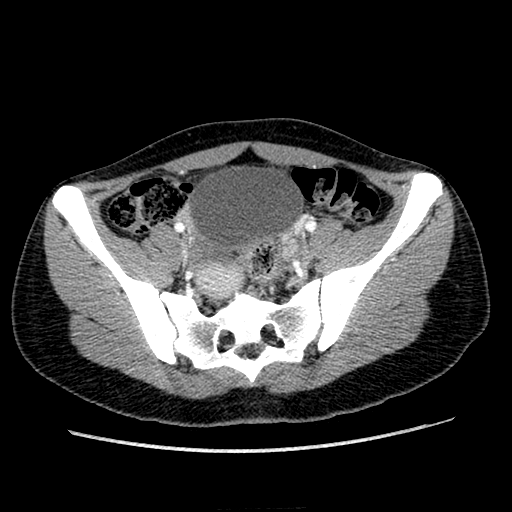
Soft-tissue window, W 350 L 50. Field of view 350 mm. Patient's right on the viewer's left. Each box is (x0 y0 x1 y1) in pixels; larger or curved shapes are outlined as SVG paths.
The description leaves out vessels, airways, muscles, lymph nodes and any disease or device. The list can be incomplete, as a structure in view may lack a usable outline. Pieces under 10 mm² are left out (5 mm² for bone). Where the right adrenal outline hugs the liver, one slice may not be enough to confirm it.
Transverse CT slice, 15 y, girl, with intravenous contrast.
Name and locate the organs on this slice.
Large bowel: outline M159 175H169L178 181H188L193 184V189L183 210L172 220L157 225L142 234L116 226L106 212L111 199L121 194L133 182Z; outline M268 240H275L280 245L279 265L274 276L269 281L264 284H259L248 275L244 263L239 258V252L242 248Z; outline M293 165L310 168L328 165L352 168L379 194V210L369 221L354 223L335 211L327 210L320 203L309 202L290 174V168Z
Bladder: outline M233 167L265 168L286 175L302 197L303 206L296 223L285 231L238 247H217L203 241L189 216L192 193L207 177Z
Gonad: outline M195 241L201 242L212 247L217 252V256L195 263L190 257V246Z
Uterus with cervix: outline M214 260L236 262L241 264L243 268V278L238 289L232 295L222 300H212L206 297L199 289L195 280L196 267L202 262Z
Bone: outline M418 173L434 175L440 181L442 192L414 231L373 273L338 338L320 350L321 322L299 361L275 360L268 363L252 382L244 373L229 366L195 367L188 356L175 350V361L171 364L158 358L146 341L124 289L108 267L81 242L52 201L61 187L78 188L104 247L126 275L150 283L159 295L168 292L187 297L202 315L210 318L228 306L236 293L282 305L302 287L311 286L318 279L321 281L329 273L370 260L395 229L413 177Z with a hole M265 323H272L283 339L285 345L280 350L267 346L255 360L241 359L231 349L223 354L217 352L215 345L221 329H229L236 342L243 343L257 341L259 330Z
Body surface (skin): outline M260 118H291L325 126L386 154L428 166L445 178L469 215L483 257L489 290V317L481 334L442 377L422 389L363 411L310 425L281 423L185 429L128 419L82 401L41 376L24 358L14 337L11 299L24 242L38 209L50 191L67 178L111 164L180 130L211 122Z